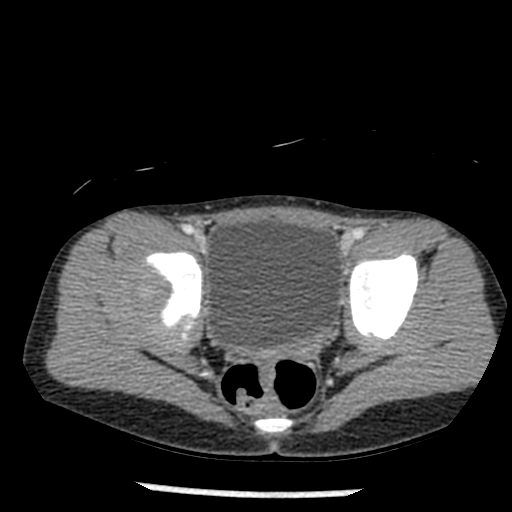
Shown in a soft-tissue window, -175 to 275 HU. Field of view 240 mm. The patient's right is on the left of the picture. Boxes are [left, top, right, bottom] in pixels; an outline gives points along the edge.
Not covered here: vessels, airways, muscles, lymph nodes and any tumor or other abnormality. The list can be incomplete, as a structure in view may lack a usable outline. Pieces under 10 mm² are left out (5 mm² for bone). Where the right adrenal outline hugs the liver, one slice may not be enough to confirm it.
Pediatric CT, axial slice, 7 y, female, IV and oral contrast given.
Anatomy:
| Label | Position |
|---|---|
| Urinary bladder | outline 262,219 329,228 335,232 343,263 339,314 322,331 285,346 238,349 218,345 208,334 206,315 205,256 210,230 219,224 |
| Rectum | outline 273,355 297,358 311,366 318,382 312,400 301,409 278,414 252,414 227,407 220,399 217,389 223,370 240,358 |
| Bones | outline 176,252 185,252 191,255 199,266 201,272 200,307 195,317 187,314 183,315 175,324 168,327 163,322 161,314 173,292 172,284 146,259 155,253; [255, 418, 291, 431]; outline 402,254 410,255 415,260 417,271 416,289 406,316 392,336 383,339 371,332 366,336 357,329 352,318 352,272 361,262 393,259 |
| Skin surface | outline 262,194 301,196 360,208 418,212 453,227 480,250 500,285 505,310 495,345 478,381 445,425 417,439 356,455 236,458 152,443 64,409 43,395 26,365 26,337 50,266 73,235 109,214 131,207 |